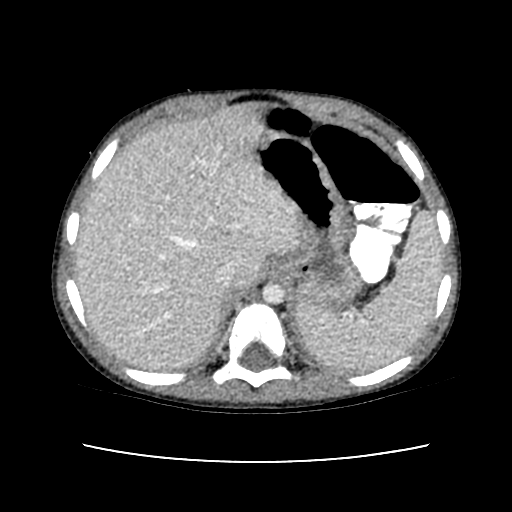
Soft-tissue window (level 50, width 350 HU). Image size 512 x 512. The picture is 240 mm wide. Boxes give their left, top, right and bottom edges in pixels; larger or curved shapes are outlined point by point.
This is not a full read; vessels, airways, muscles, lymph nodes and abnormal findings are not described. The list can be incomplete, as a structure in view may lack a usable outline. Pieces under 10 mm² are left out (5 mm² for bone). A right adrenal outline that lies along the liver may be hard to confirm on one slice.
CT, axial slice, 3 y, male, with intravenous contrast.
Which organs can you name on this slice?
Liver, spinal canal, stomach, large intestine and spleen.
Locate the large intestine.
Outline (275, 102) (339, 116) (376, 132) (393, 146) (416, 176) (422, 202) (414, 210) (393, 266) (381, 282) (368, 284) (351, 263) (344, 206) (313, 146) (301, 136) (266, 131) (262, 127) (268, 108).
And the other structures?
- Liver: outline (262, 101) (268, 104) (255, 139) (253, 161) (259, 172) (294, 209) (301, 226) (301, 241) (291, 251) (268, 255) (254, 285) (234, 287) (225, 296) (213, 341) (200, 361) (173, 372) (153, 372) (123, 363) (106, 349) (94, 332) (76, 281) (76, 242) (90, 194) (113, 158) (144, 132) (227, 106)
- Spinal canal: left=241, top=341, right=272, bottom=372
- Stomach: outline (266, 134) (282, 134) (303, 140) (321, 165) (340, 207) (347, 260) (364, 285) (361, 296) (350, 305) (333, 308) (298, 300) (293, 279) (279, 266) (282, 260) (295, 256) (301, 250) (304, 225) (294, 205) (256, 163) (256, 144)
- Spleen: outline (421, 210) (428, 210) (435, 219) (441, 252) (435, 306) (421, 335) (398, 357) (376, 368) (351, 370) (320, 361) (307, 348) (300, 334) (295, 311) (298, 302) (339, 311) (361, 308) (394, 276) (412, 220)
- Bones: left=66, top=213, right=79, bottom=243; left=66, top=280, right=85, bottom=324; left=92, top=140, right=116, bottom=178; left=126, top=370, right=183, bottom=385; outline (253, 304) (263, 304) (274, 312) (282, 330) (284, 346) (281, 354) (278, 355) (259, 338) (255, 337) (242, 348) (236, 358) (236, 363) (256, 373) (266, 369) (283, 367) (290, 376) (289, 378) (269, 379) (258, 386) (254, 386) (241, 378) (230, 378) (218, 383) (213, 377) (230, 360) (229, 338) (232, 334) (235, 319) (244, 308); outline (407, 357) (409, 357) (410, 360) (402, 369) (377, 383) (368, 385) (356, 385) (350, 381) (351, 378) (370, 374) (395, 361); left=397, top=141, right=423, bottom=179; left=436, top=275, right=450, bottom=316; left=437, top=210, right=450, bottom=243
- Skin surface: outline (237, 88) (323, 93) (364, 104) (407, 133) (439, 181) (458, 233) (461, 258) (459, 297) (443, 343) (429, 362) (403, 383) (376, 393) (310, 407) (198, 407) (149, 397) (117, 385) (81, 355) (65, 332) (52, 295) (54, 244) (68, 195) (97, 144) (121, 118) (154, 100) (185, 91)